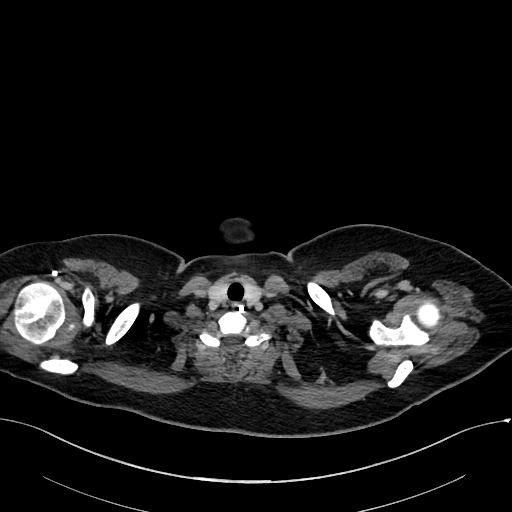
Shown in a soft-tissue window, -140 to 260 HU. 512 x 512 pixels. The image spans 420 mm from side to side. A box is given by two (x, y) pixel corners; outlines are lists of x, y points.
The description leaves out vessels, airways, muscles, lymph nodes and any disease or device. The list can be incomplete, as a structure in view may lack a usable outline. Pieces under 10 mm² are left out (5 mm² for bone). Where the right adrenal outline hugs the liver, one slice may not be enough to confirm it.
Transverse CT slice, 15 y, boy, with contrast.
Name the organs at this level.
Spinal canal and esophagus.
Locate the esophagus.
Outline (237, 303) (243, 303) (247, 306) (252, 306) (256, 312) (254, 318) (250, 321) (241, 312) (232, 311) (231, 305).
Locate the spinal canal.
Outline (232, 336) (243, 338) (243, 342) (239, 347) (230, 348) (224, 344) (223, 338).
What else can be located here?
- Skeleton: outline (37, 283) (46, 284) (58, 293) (64, 313) (64, 320) (55, 330) (53, 336) (40, 343) (35, 343) (18, 331) (15, 313) (15, 304) (22, 290) (27, 286); outline (51, 359) (68, 360) (75, 364) (77, 367) (70, 373) (50, 371) (44, 368) (41, 364); outline (86, 289) (91, 293) (94, 299) (93, 319) (89, 325) (86, 325) (84, 323) (85, 310) (82, 301) (82, 296); outline (132, 304) (138, 305) (137, 315) (132, 324) (126, 332) (116, 341) (110, 344) (106, 343) (107, 335) (116, 318) (127, 307); outline (203, 333) (206, 333) (216, 338) (219, 344) (217, 346) (206, 345) (200, 338) (201, 334); outline (228, 312) (237, 312) (245, 318) (245, 323) (243, 327) (237, 333) (224, 333) (220, 328) (218, 321) (223, 315); outline (261, 334) (266, 334) (268, 337) (267, 339) (264, 339) (257, 345) (250, 346) (245, 342) (247, 338) (250, 336) (257, 336) (259, 339); outline (311, 282) (317, 284) (328, 295) (331, 307) (333, 309) (332, 314) (318, 305) (311, 298) (308, 292) (308, 284); outline (405, 315) (409, 317) (411, 322) (417, 328) (427, 334) (428, 339) (426, 342) (420, 345) (415, 345) (407, 343) (378, 344) (374, 341) (370, 335) (370, 330) (374, 321) (378, 321) (387, 328) (396, 329) (401, 325); outline (406, 360) (409, 360) (412, 363) (411, 371) (398, 385) (393, 387) (389, 386) (388, 382) (394, 376) (398, 366); outline (427, 303) (433, 305) (437, 309) (438, 317) (435, 323) (432, 325) (427, 325) (423, 323) (418, 316) (418, 311) (420, 308)
- Outer skin contour: outline (352, 224) (378, 224) (443, 242) (510, 282) (510, 352) (476, 375) (392, 419) (354, 431) (318, 437) (259, 437) (182, 427) (123, 409) (73, 401) (0, 371) (1, 252) (33, 242) (65, 240) (88, 234) (124, 234) (158, 244) (188, 259) (241, 250) (280, 253) (329, 230); outline (233, 220) (240, 220) (249, 229) (249, 236) (246, 240) (238, 243) (227, 237) (225, 233) (225, 228) (227, 224)